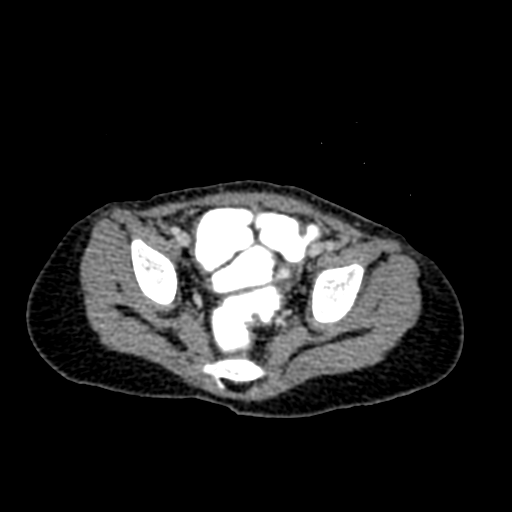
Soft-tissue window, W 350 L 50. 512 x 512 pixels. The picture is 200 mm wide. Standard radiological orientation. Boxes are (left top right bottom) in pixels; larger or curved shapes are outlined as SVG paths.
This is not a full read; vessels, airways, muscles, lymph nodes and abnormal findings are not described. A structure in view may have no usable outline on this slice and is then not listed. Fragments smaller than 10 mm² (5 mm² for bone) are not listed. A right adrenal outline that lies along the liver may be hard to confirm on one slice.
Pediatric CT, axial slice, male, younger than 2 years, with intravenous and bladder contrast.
Outlined structures:
The large intestine is at outline M224 206L278 212L314 222L321 228V237L309 244L298 270L283 290L285 299L281 308L266 326L247 321L221 305L208 289L194 261L191 234L195 222L207 210Z; 16.1 cm². Rectum at (208 305 255 355); 2.7 cm². Bones at (131 239 176 304); outline M236 357L246 358L257 366L262 371V373L254 379L249 380H235L221 376L219 378V381L223 384V388L220 389L212 376L201 370V367L207 362L211 364L219 360H225L228 358Z; (312 264 363 322). Skin surface at outline M232 181H265L306 190L391 229L429 257L451 283L463 315L462 345L451 370L433 384L397 398L309 416L268 418L242 414L202 400L136 396L76 382L60 374L43 359L27 325L31 288L54 247L80 219L112 203Z.